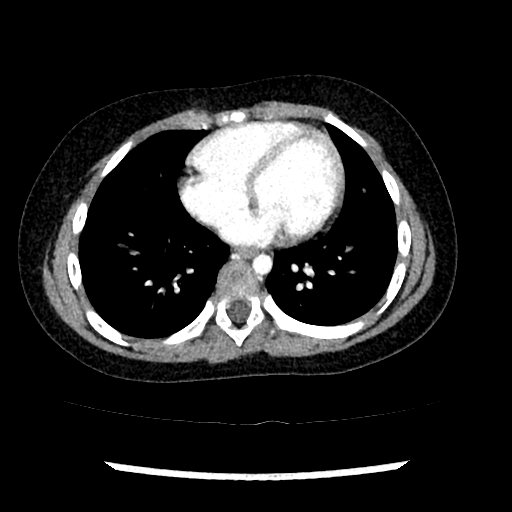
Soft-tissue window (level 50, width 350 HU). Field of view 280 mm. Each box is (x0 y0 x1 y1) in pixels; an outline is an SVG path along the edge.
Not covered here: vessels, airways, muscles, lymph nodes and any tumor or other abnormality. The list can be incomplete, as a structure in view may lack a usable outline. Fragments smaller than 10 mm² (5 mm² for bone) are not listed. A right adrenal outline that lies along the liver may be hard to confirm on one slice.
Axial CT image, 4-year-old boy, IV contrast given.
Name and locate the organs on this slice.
Right lung: outline M168 130H200L203 133L183 155L177 168L175 187L189 216L227 247V258L218 268L213 288L201 310L192 320L167 335L139 337L111 325L92 304L82 277L80 239L90 205L103 180L128 153L151 136Z with a hole M118 241L143 254L131 256L115 245Z with a hole M187 265L194 272L181 278L178 296L169 287L165 297L155 293L160 285Z with a hole M150 278L155 283L145 287L142 283Z. Heart at outline M300 120L317 122L325 128L343 168L344 187L339 207L320 230L305 241L290 246L233 244L192 216L180 197L178 181L187 156L200 140L215 130L235 124Z. Spinal canal at (227 298 249 322). Esophagus: (238 246 258 257). Left lung: outline M329 126L340 130L357 144L375 167L393 206L397 247L391 276L381 296L360 315L341 323L324 325L307 323L289 315L274 300L266 279L278 253L314 248L316 245L324 252L328 248L320 241L339 218L346 195V170Z with a hole M354 242L356 246L348 257L341 261L335 258L347 243Z with a hole M293 261L299 265L309 261L314 266L317 276L314 292L305 288L300 292L294 290L295 284L306 276L291 272L289 265Z. Skeleton: (67 253 81 288); (72 203 86 233); outline M89 311L95 313L109 326L113 328L120 335L121 339L127 344L122 345L116 343L97 331L88 320L87 313Z; outline M129 142L131 143L130 146L123 157L115 166L103 175L102 172L112 156L121 147Z; outline M208 301L211 302L213 306V311L198 335L188 338L179 343H165L166 340L171 336L189 325L201 313Z; outline M252 297H257L259 300V307L263 317L261 321L251 329L250 332L242 340L240 345H238L235 342V340L216 322L217 306L221 301L225 300V312L231 322L228 327L230 329L242 330L247 327V319L252 308V301L250 298Z; (230 112 244 121); outline M267 296L271 297L273 302L283 313L305 324L333 327L361 322L362 325L353 333L342 338H315L298 332L282 329L264 306V301Z; outline M329 114H331L357 133L364 141L365 145L360 144L340 128L326 121L325 119Z; outline M400 264H403L405 267L402 282L392 300L379 313L378 312L387 301V291L395 269Z; (382 171 399 203); (398 221 411 255). Outer skin contour: outline M294 74L332 76L373 91L403 115L431 156L453 213L457 261L448 301L429 330L408 347L385 359L342 373L258 375L169 383L107 375L83 364L55 343L38 323L26 300L18 266V235L30 190L66 133L92 112L128 96L175 88L225 86Z.